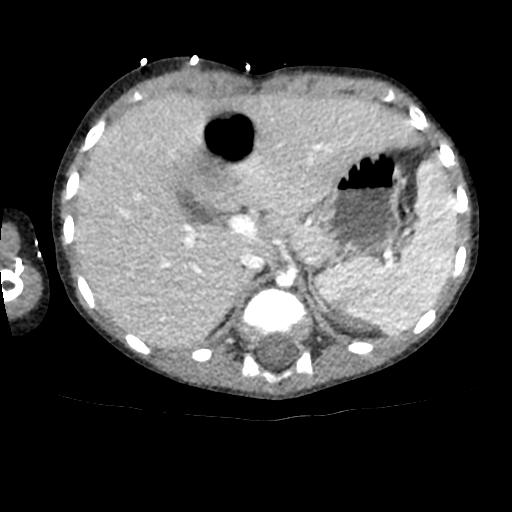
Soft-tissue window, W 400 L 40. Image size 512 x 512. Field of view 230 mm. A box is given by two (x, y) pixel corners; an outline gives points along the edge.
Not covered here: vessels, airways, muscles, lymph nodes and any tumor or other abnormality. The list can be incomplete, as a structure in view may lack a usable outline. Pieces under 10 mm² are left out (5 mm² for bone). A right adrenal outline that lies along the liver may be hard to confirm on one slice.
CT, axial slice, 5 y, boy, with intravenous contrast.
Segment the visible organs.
- Spinal canal: (256, 334)-(294, 368)
- Liver: outline (166, 95) (355, 99) (396, 115) (418, 131) (427, 143) (417, 147) (370, 151) (351, 160) (313, 207) (283, 218) (281, 226) (285, 237) (270, 241) (277, 253) (274, 259) (265, 260) (250, 253) (243, 253) (238, 258) (243, 270) (233, 301) (211, 331) (186, 345) (161, 346) (127, 331) (100, 303) (80, 260) (76, 214) (82, 176) (102, 136) (135, 106) with a hole (232, 110) (245, 111) (252, 117) (255, 144) (243, 163) (227, 167) (204, 149) (201, 129) (208, 117) with a hole (178, 183) (190, 185) (217, 211) (234, 211) (245, 205) (258, 227) (257, 236) (248, 238) (228, 228) (206, 228) (192, 223) (173, 199) (171, 190)
- Gallbladder: outline (177, 186) (187, 186) (191, 188) (211, 210) (216, 218) (216, 221) (212, 225) (205, 226) (193, 221) (186, 216) (180, 209) (174, 195) (174, 188)
- Spleen: outline (427, 159) (441, 165) (451, 188) (456, 220) (453, 257) (443, 287) (432, 305) (406, 329) (390, 334) (328, 300) (317, 289) (315, 278) (325, 270) (354, 258) (377, 257) (385, 266) (399, 260) (402, 248) (414, 232) (417, 170)
- Stomach: outline (373, 152) (391, 154) (401, 166) (397, 228) (389, 243) (381, 249) (357, 256) (342, 255) (326, 232) (327, 202) (346, 168) (358, 158)
- Pancreas: outline (288, 216) (296, 217) (299, 223) (303, 225) (319, 226) (327, 236) (335, 253) (335, 257) (319, 267) (314, 265) (315, 260) (313, 257) (310, 256) (305, 259) (300, 259) (294, 252) (284, 227) (284, 221)
- Large intestine: (202, 113)-(253, 166)
- Right adrenal gland: outline (246, 269) (250, 269) (254, 273) (244, 287) (235, 305) (235, 300) (242, 276)
- Left adrenal gland: outline (308, 269) (310, 271) (311, 283) (321, 301) (327, 308) (327, 312) (324, 312) (321, 309) (310, 291) (308, 282)
- Bones: (0, 269)-(23, 301); (63, 216)-(74, 242); (66, 172)-(79, 198); (78, 276)-(94, 307); (83, 121)-(104, 150); (126, 334)-(149, 353); (192, 349)-(211, 361); (242, 356)-(259, 376); (243, 289)-(305, 333); (263, 372)-(275, 381); (296, 353)-(311, 373); (349, 342)-(372, 354); (385, 91)-(393, 100); (408, 107)-(427, 129); (414, 309)-(435, 333); (438, 144)-(454, 166); (452, 246)-(465, 276); (454, 186)-(467, 212)
- Skin surface: outline (173, 56) (208, 58) (248, 72) (297, 65) (364, 68) (397, 79) (426, 104) (453, 137) (464, 157) (474, 185) (479, 216) (477, 256) (471, 276) (447, 319) (426, 342) (399, 361) (368, 375) (300, 397) (266, 400) (194, 387) (144, 367) (102, 337) (58, 292) (34, 327) (20, 330) (11, 323) (1, 305) (3, 299) (0, 295) (1, 216) (11, 212) (23, 214) (44, 231) (60, 162) (88, 110) (110, 85) (135, 67)